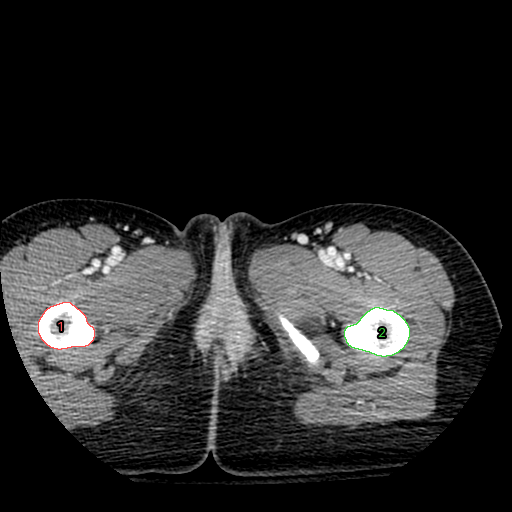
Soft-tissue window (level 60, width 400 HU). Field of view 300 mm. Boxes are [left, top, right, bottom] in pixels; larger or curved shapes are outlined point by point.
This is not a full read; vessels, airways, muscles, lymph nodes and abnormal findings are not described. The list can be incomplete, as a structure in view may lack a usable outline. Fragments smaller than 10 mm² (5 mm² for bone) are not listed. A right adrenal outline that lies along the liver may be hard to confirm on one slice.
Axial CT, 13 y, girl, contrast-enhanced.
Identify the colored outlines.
1: right proximal femur
2: left proximal femur
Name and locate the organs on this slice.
Right proximal femur: outline 62,302 70,302 79,309 85,315 87,322 93,327 94,337 88,345 57,349 50,347 41,339 38,333 38,321 40,317 47,308. The left proximal femur is at outline 374,307 393,310 405,320 409,327 409,337 406,344 402,349 392,355 381,356 351,347 344,337 345,328 355,324 367,311. Other bones at outline 280,316 285,318 317,350 319,355 314,363 310,362 293,342 288,332 282,325. Skin surface at outline 56,198 124,202 154,212 177,225 203,212 217,216 248,212 273,223 319,206 346,202 406,208 434,220 464,246 489,287 501,319 501,328 477,384 455,416 428,445 386,475 236,485 213,461 208,460 178,483 141,483 104,462 64,426 34,384 10,328 0,282 1,224 8,215 25,206.